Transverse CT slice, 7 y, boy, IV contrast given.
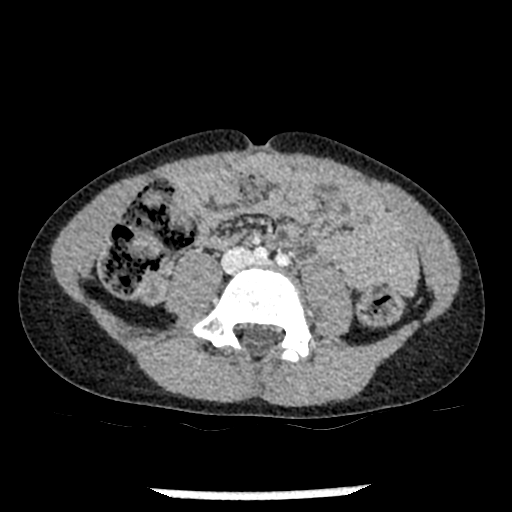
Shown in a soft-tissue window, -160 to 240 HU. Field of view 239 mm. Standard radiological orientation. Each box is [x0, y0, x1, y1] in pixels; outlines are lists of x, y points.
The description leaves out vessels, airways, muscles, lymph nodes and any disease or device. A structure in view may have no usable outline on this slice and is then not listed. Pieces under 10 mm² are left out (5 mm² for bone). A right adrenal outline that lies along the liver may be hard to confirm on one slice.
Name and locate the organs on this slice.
- Large intestine: outline 161,176 178,183 171,202 171,215 175,219 197,212 204,226 203,237 195,246 166,253 158,270 145,275 137,297 119,297 104,285 98,275 98,254 131,198 147,183; [235, 171, 267, 202]; [356, 283, 404, 327]
- Small intestine: outline 182,250 184,251 179,255 175,261 169,280 168,291 165,300 157,304 147,305 142,303 140,298 144,289 146,277 151,273 157,272 161,268 165,256; outline 256,153 288,154 317,160 354,176 377,192 396,212 415,245 418,279 413,295 403,295 380,280 364,289 355,289 334,265 326,261 315,260 297,267 285,249 268,249 263,237 273,234 278,224 292,226 296,220 291,215 274,219 264,212 237,213 209,234 219,240 246,229 247,233 237,244 225,251 203,246 206,226 201,213 189,210 177,217 173,214 173,203 181,183 171,174 with a hole 242,169 256,171 267,180 270,192 266,198 248,204 239,197 233,176
- Bones: outline 252,268 281,274 297,293 310,338 307,354 299,354 296,361 282,357 286,349 281,344 286,331 275,324 234,324 232,331 239,348 231,345 217,347 193,331 194,326 215,309 235,275
- Skin surface: outline 206,130 232,130 256,140 285,132 320,135 389,166 439,202 465,234 475,256 483,288 481,336 460,374 436,393 395,409 327,419 285,419 204,415 117,401 86,391 49,367 31,344 19,310 20,276 37,234 69,197 101,174 152,148